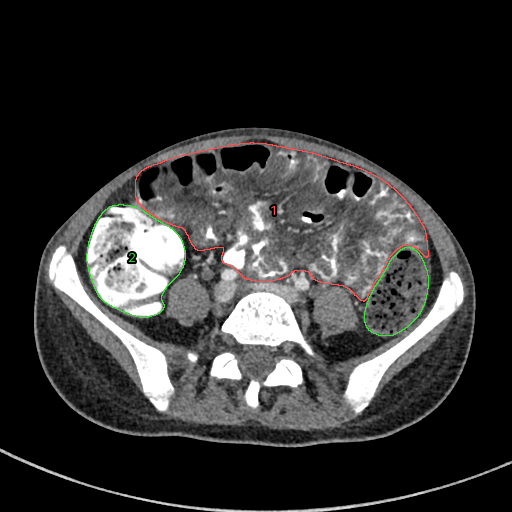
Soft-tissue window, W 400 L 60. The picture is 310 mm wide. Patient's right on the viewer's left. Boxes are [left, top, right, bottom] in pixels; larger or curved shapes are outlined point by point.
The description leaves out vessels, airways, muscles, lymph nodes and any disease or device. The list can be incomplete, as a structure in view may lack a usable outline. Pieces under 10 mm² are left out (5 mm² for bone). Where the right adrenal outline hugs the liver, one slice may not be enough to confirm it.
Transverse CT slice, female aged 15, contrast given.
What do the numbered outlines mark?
1: small intestine
2: large intestine
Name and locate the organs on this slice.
| Organ or tissue | Where |
|---|---|
| Small intestine | outline 250,142 312,152 381,178 405,199 419,218 426,233 428,256 410,245 398,248 387,260 364,301 348,288 317,281 304,270 295,270 280,279 255,281 242,277 222,262 222,247 195,249 181,227 157,218 136,200 135,179 144,168 183,154; 106.8 cm² |
| Large intestine | outline 118,204 143,210 172,228 182,240 185,250 183,267 164,290 161,296 164,307 155,315 139,317 112,307 98,296 90,278 86,253 92,229 105,209; outline 404,247 416,250 424,262 428,275 425,302 418,316 407,327 393,335 378,335 368,330 365,325 366,303 391,258; 45.1 cm² |
| Bones | outline 61,246 64,247 64,252 71,257 84,291 97,308 124,331 157,349 164,356 167,376 173,388 166,397 165,409 158,409 150,400 151,396 144,391 134,359 119,337 59,289 54,284 54,280 50,278 49,266 52,257; [188, 354, 195, 359]; [211, 353, 240, 379]; outline 257,292 272,293 285,301 311,353 296,341 284,340 277,345 241,343 231,333 222,330 224,322 239,301 247,295; [245, 381, 259, 407]; [264, 359, 302, 387]; outline 452,272 458,276 462,284 463,298 461,302 455,306 448,316 387,367 367,404 357,412 355,410 356,405 346,396 350,376 355,368 382,354 409,335 429,314 444,281 450,277 |
| Skin surface | outline 235,128 276,128 300,132 362,156 411,188 457,240 473,276 473,335 465,365 455,385 422,419 376,439 299,447 223,443 176,436 137,436 108,429 85,418 63,400 49,381 36,349 34,296 40,259 50,239 85,202 122,172 189,138 |